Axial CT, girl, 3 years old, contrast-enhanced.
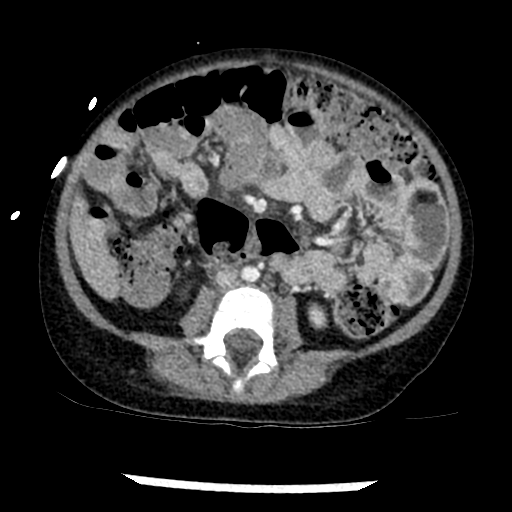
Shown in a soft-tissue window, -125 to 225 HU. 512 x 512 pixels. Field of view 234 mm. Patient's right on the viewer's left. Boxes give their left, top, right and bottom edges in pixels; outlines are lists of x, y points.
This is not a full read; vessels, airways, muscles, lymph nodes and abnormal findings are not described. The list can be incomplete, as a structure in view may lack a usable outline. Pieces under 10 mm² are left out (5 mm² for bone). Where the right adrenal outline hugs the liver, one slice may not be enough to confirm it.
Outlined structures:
Liver: outline (77, 193) (81, 193) (83, 196) (87, 214) (94, 221) (101, 234) (117, 277) (119, 291) (117, 296) (112, 299) (102, 297) (93, 289) (74, 256) (70, 237) (70, 216) (74, 197). The small intestine is at outline (247, 63) (270, 63) (285, 69) (289, 77) (285, 106) (290, 110) (308, 110) (320, 134) (339, 150) (351, 150) (364, 159) (381, 160) (403, 173) (406, 181) (418, 178) (439, 186) (448, 212) (448, 240) (435, 278) (417, 302) (412, 305) (394, 303) (377, 285) (367, 285) (355, 278) (330, 295) (312, 283) (292, 284) (270, 273) (267, 266) (274, 257) (297, 256) (312, 249) (335, 246) (339, 248) (337, 257) (344, 266) (359, 266) (364, 263) (361, 252) (378, 227) (358, 201) (347, 202) (332, 218) (319, 222) (309, 215) (302, 201) (275, 199) (254, 186) (224, 189) (218, 182) (218, 174) (224, 160) (225, 143) (219, 137) (204, 137) (191, 152) (191, 158) (207, 180) (207, 191) (191, 198) (177, 179) (170, 179) (161, 189) (156, 212) (146, 217) (124, 215) (105, 195) (83, 180) (81, 170) (89, 149) (115, 117) (139, 96) (165, 82) (195, 72). The large intestine is at outline (89, 198) (107, 203) (122, 229) (131, 237) (148, 229) (160, 230) (172, 223) (186, 236) (186, 250) (175, 270) (169, 293) (159, 307) (137, 308) (121, 296) (118, 273) (107, 242) (87, 208); outline (205, 195) (237, 206) (251, 217) (271, 216) (281, 220) (295, 236) (302, 251) (295, 255) (267, 255) (233, 265) (212, 262) (197, 245) (193, 219) (194, 202); outline (301, 72) (347, 88) (395, 116) (427, 150) (440, 179) (433, 182) (378, 157) (365, 158) (356, 150) (324, 136) (308, 108) (287, 106) (290, 81); outline (352, 282) (378, 287) (392, 303) (401, 309) (403, 313) (401, 318) (368, 339) (353, 340) (345, 336) (334, 322) (332, 308) (340, 290). Right kidney at left=173, top=279, right=196, bottom=304. Left kidney: left=305, top=299, right=328, bottom=332. The skeleton is at outline (242, 287) (262, 292) (271, 304) (272, 350) (276, 362) (269, 367) (267, 372) (249, 376) (250, 370) (260, 361) (258, 357) (264, 344) (263, 339) (252, 328) (235, 327) (224, 335) (225, 353) (222, 357) (229, 367) (229, 373) (214, 363) (216, 356) (206, 358) (204, 345) (196, 341) (206, 337) (210, 332) (224, 296) (229, 291). The outer skin contour is at outline (233, 48) (312, 52) (344, 62) (375, 78) (411, 106) (432, 129) (453, 161) (467, 194) (474, 253) (469, 288) (457, 321) (439, 353) (418, 377) (387, 406) (354, 423) (329, 427) (276, 427) (147, 417) (115, 405) (83, 385) (62, 362) (46, 330) (38, 280) (39, 242) (44, 211) (60, 161) (96, 114) (141, 80) (189, 56).